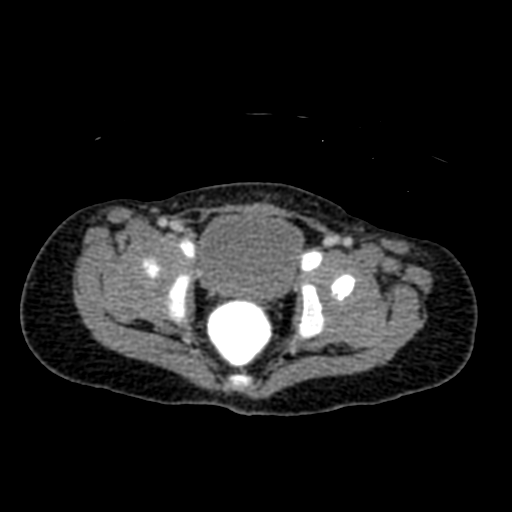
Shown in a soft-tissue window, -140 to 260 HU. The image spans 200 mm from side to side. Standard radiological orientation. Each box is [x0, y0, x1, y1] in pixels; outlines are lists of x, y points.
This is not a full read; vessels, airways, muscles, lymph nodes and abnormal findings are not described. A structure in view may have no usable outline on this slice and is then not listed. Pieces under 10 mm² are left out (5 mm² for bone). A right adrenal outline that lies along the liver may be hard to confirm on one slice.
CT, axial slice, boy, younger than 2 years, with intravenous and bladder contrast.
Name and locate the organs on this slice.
- Urinary bladder: outline 223,215 276,218 299,231 302,242 288,292 280,296 228,296 201,283 196,271 200,240 209,224
- Rectum: outline 235,298 247,299 259,304 267,313 273,328 271,340 260,356 250,365 239,368 226,365 206,335 206,318 209,311 216,304
- Right femoral head: [141, 256, 160, 279]
- Left femoral head: [330, 274, 355, 301]
- Other bones: [169, 275, 188, 319]; [180, 241, 193, 257]; [230, 375, 250, 386]; outline 306,284 312,285 315,288 318,301 321,305 321,315 323,317 323,324 321,330 318,333 305,337 300,333 299,325 301,323 301,318 304,309 302,287; [302, 251, 321, 271]
- Outer skin contour: outline 245,182 297,187 319,195 369,223 446,248 465,269 477,301 474,341 464,365 441,384 391,400 313,414 270,416 244,414 204,404 156,402 88,386 56,374 33,353 21,325 23,288 39,250 60,223 83,208 106,201 160,199 202,187